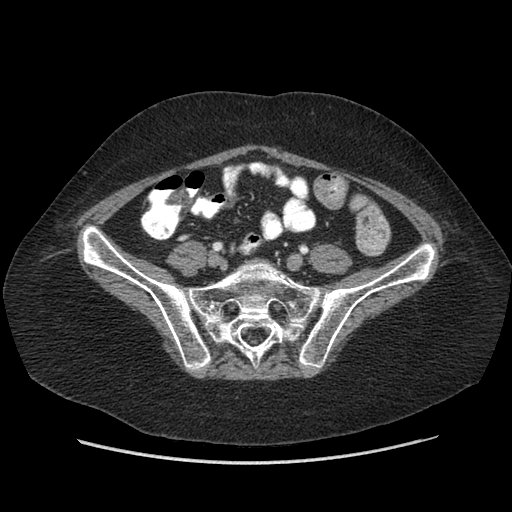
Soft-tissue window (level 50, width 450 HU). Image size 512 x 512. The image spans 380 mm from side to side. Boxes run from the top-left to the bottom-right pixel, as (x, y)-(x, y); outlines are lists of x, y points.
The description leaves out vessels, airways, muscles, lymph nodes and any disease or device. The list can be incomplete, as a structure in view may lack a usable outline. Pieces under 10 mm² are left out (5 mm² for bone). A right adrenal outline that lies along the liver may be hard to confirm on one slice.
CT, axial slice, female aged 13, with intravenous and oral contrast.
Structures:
Small intestine: outline (248, 162) (270, 164) (288, 177) (300, 176) (304, 179) (309, 189) (307, 203) (313, 211) (315, 225) (307, 231) (286, 230) (279, 236) (263, 242) (252, 255) (233, 255) (229, 251) (230, 244) (235, 240) (240, 240) (247, 233) (256, 232) (263, 212) (269, 210) (278, 214) (282, 204) (291, 197) (291, 192) (286, 187) (276, 185) (269, 177) (248, 171) (237, 179) (235, 183) (237, 197) (233, 199) (224, 184) (223, 171) (229, 165)
Large intestine: outline (190, 169) (201, 169) (205, 173) (203, 189) (205, 192) (212, 190) (225, 192) (229, 197) (228, 206) (211, 220) (186, 217) (167, 238) (150, 236) (141, 228) (139, 218) (148, 203) (152, 186) (165, 176); outline (324, 173) (338, 173) (352, 178) (382, 210) (391, 230) (389, 245) (382, 255) (374, 257) (358, 249) (356, 244) (357, 214) (352, 208) (330, 209) (315, 199) (312, 193) (313, 181) (317, 175)
Bones: outline (89, 227) (95, 228) (139, 272) (156, 281) (172, 285) (183, 293) (189, 308) (190, 319) (209, 355) (209, 360) (204, 365) (188, 367) (185, 364) (185, 359) (160, 307) (147, 290) (113, 271) (84, 260) (83, 233); outline (256, 264) (267, 265) (285, 279) (319, 292) (307, 323) (297, 337) (272, 343) (259, 357) (257, 366) (236, 344) (227, 339) (217, 341) (211, 336) (206, 316) (194, 306) (189, 293) (190, 288) (216, 284) (245, 266) with a hole (228, 301) (235, 302) (239, 311) (231, 321) (224, 322) (219, 311) with a hole (276, 301) (288, 313) (283, 325) (274, 320) (267, 310) (270, 303) with a hole (247, 327) (262, 327) (269, 335) (260, 344) (250, 345) (240, 335); outline (426, 244) (431, 246) (434, 253) (427, 275) (423, 279) (395, 283) (369, 293) (351, 309) (320, 367) (300, 361) (303, 346) (322, 316) (322, 303) (327, 293) (367, 284) (392, 270)
Skin surface: outline (205, 91) (258, 95) (315, 92) (339, 96) (385, 116) (426, 148) (511, 262) (510, 292) (499, 332) (487, 363) (473, 384) (451, 399) (416, 415) (354, 435) (277, 447) (227, 447) (146, 435) (101, 411) (64, 399) (32, 377) (18, 349) (2, 296) (2, 283) (18, 246) (69, 180) (117, 128) (158, 102)